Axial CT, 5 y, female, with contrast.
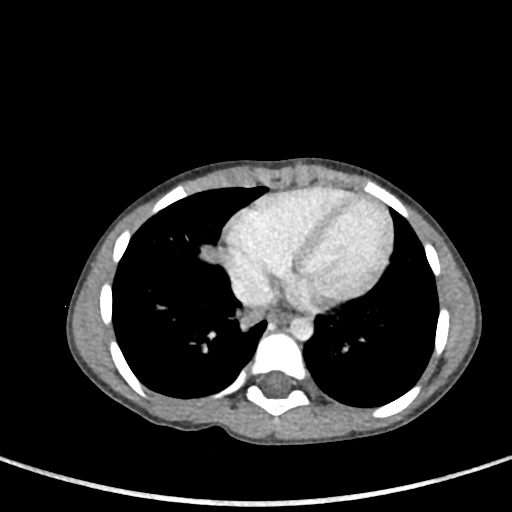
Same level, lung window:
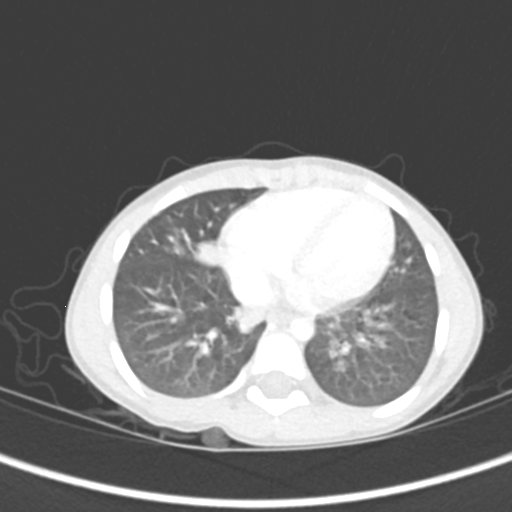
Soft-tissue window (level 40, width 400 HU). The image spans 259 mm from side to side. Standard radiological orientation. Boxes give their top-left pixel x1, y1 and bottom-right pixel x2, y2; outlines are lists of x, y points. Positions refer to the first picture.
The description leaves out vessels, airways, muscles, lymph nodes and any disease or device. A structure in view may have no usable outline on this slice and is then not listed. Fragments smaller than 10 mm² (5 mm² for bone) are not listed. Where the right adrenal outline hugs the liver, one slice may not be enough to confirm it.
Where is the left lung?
Outline [393, 211, 417, 237, 433, 275, 437, 295, 433, 347, 421, 374, 404, 393, 380, 405, 350, 405, 326, 393, 316, 382, 306, 364, 304, 347, 316, 332, 318, 318, 330, 316, 337, 323, 340, 314, 362, 299, 392, 263, 396, 239] with a hole [358, 333, 368, 340, 368, 346, 356, 341] with a hole [334, 340, 339, 343, 347, 341, 350, 350, 332, 358, 329, 350].
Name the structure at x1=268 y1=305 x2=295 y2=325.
Esophagus.
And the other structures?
- Spinal canal: x1=261 y1=370 x2=289 y2=397
- Right lung: outline [261, 187, 264, 191, 234, 211, 221, 227, 219, 236, 214, 241, 200, 243, 195, 253, 200, 262, 218, 266, 225, 274, 229, 289, 238, 302, 227, 320, 235, 321, 242, 333, 249, 332, 261, 322, 265, 323, 252, 355, 228, 385, 213, 393, 175, 397, 150, 388, 128, 364, 112, 318, 114, 279, 132, 237, 153, 216, 194, 194, 222, 188] with a hole [211, 329, 215, 329, 218, 335, 210, 342, 205, 335] with a hole [191, 339, 207, 341, 210, 352, 200, 354, 198, 346, 187, 344]
- Heart: outline [304, 186, 333, 186, 362, 192, 387, 208, 393, 239, 383, 271, 363, 293, 310, 313, 302, 313, 282, 302, 264, 306, 243, 303, 232, 289, 219, 254, 224, 226, 261, 196]
- Skeleton: x1=100 y1=286 x2=111 y2=321; outline [112, 344, 115, 344, 121, 352, 125, 362, 139, 384, 141, 389, 140, 393, 127, 382, 114, 363, 111, 353]; x1=114 y1=233 x2=128 y2=259; x1=155 y1=187 x2=184 y2=209; x1=226 y1=374 x2=244 y2=392; outline [251, 387, 257, 388, 266, 398, 271, 400, 285, 399, 292, 392, 297, 390, 305, 396, 307, 401, 304, 404, 292, 407, 280, 414, 275, 415, 255, 403, 248, 397, 248, 390]; x1=253 y1=334 x2=303 y2=377; outline [369, 183, 374, 184, 393, 196, 403, 206, 406, 211, 405, 214, 402, 214, 381, 199, 367, 191, 366, 186]; outline [414, 388, 418, 390, 417, 394, 403, 409, 384, 417, 378, 417, 375, 414, 376, 411, 383, 406, 396, 400]; x1=426 y1=246 x2=439 y2=273; x1=436 y1=311 x2=448 y2=351
- Outer skin contour: outline [290, 158, 324, 158, 368, 170, 417, 202, 448, 236, 469, 271, 481, 310, 477, 346, 456, 382, 431, 407, 396, 429, 357, 441, 316, 447, 258, 445, 215, 429, 175, 429, 149, 421, 108, 396, 77, 364, 66, 330, 74, 288, 106, 229, 138, 198, 188, 170, 226, 161]